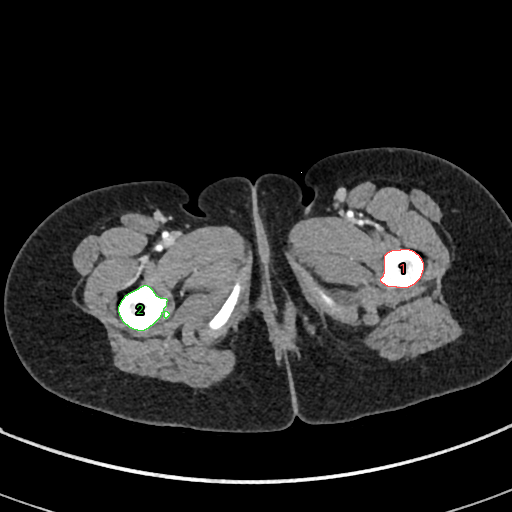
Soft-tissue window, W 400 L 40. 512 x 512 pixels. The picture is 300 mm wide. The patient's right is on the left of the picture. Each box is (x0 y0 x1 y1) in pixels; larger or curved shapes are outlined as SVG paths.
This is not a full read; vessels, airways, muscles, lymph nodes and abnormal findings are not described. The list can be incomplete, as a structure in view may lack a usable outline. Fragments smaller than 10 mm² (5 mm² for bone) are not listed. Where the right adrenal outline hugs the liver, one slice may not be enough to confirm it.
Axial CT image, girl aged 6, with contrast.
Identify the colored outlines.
1: upper left femur
2: upper right femur
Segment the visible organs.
- Upper right femur: (118 285 169 330); area 5.5 cm²
- Upper left femur: (380 249 423 287); area 4.7 cm²
- Remaining bones: outline M236 285L239 286V291L236 302L228 318L218 328H212L210 326V322L222 308V306L230 296Z
- Body surface (skin): outline M375 147L409 148L443 158L475 178L510 214L511 362L489 379L412 407L348 423H295L272 433L227 435L192 429L145 427L75 405L47 391L20 361L1 317V293L12 263L25 241L45 218L69 200L98 188L135 181L168 182L194 196L210 184L228 177L280 174L300 178L328 156Z